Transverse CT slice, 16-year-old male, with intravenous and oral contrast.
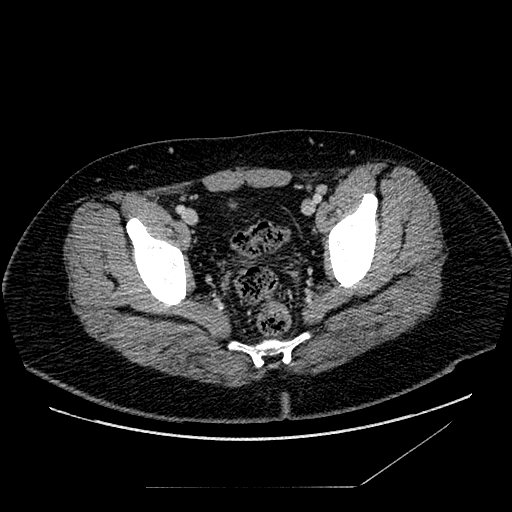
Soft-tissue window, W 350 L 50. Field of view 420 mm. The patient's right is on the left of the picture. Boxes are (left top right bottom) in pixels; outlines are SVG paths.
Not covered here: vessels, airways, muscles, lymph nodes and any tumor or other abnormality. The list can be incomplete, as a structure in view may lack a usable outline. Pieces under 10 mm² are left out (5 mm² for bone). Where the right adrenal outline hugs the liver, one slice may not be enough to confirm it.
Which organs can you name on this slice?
Large bowel and rectum.
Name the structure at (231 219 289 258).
Large bowel.
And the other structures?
Rectum: outline M250 262L267 265L278 277L275 291L276 299L288 309L291 316V328L285 335L273 338L263 337L236 293L235 276L241 267Z
Bone: outline M133 218H136L153 238L174 246L183 256L185 294L179 302L168 305L159 300L152 294L140 276L135 261L134 246L126 228L128 222Z; outline M303 334H306L307 337L303 341L296 344L291 349L290 359L287 362L283 360V353L279 349L274 347H268L262 351V363L260 365H257L252 357L246 351L241 349H232L230 347L232 343L236 342L255 350L264 342L272 340L279 342H289Z; outline M366 194H372L377 200L373 256L363 277L350 286H344L334 275L330 261L328 238L332 229L358 208Z
Body surface (skin): outline M291 129L351 132L391 142L448 170L490 206L511 242L509 295L497 338L490 349L463 361L446 376L424 387L368 409L313 421L247 425H188L139 417L89 401L28 369L12 332L1 291V277L31 220L71 175L98 158L139 144Z